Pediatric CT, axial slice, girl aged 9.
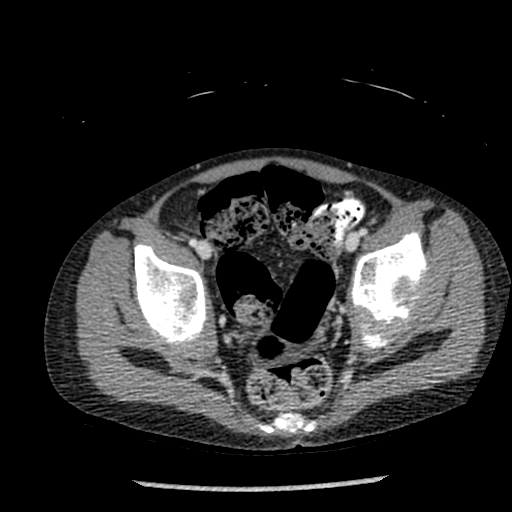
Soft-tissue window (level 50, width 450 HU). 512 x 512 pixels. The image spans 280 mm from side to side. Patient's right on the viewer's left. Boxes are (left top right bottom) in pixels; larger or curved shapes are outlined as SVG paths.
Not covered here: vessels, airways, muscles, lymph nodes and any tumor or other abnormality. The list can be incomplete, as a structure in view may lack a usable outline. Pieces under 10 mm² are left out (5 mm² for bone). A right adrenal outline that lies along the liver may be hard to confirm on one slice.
Anatomy:
The large intestine is at outline M270 163L289 166L318 180L324 186L328 202L340 196L357 198L362 202L364 211L360 220L342 238L334 262L338 274L337 292L313 337L289 355L254 367L250 364L249 353L257 327L234 319L222 303L214 279L215 252L200 235L196 201L218 180Z. Rectum: outline M298 355L318 356L329 366L332 384L327 396L320 403L306 408L268 409L253 404L246 394L245 387L250 373Z. The bones are at outline M139 244L150 246L159 259L169 264L184 268L193 265L203 269L202 277L206 288L205 319L201 330L192 339L169 342L145 318L136 290L134 249Z; (260 425 273 432); outline M283 414L297 415L302 420L305 426L314 422V427L310 431L299 429L296 433L288 429L279 428L274 423L276 419Z; outline M413 232L418 235L426 268L413 286L406 276L398 278L392 289L393 295L397 300L403 298L396 305L407 308L408 314L403 318L395 315L386 323L385 319H376L366 307L354 303L353 267L359 256L396 244L406 234Z; (363 334 386 347). Skin surface: outline M261 148L314 151L421 182L461 203L486 226L510 267V298L485 368L461 404L399 429L334 445L287 451H244L130 429L88 415L59 394L46 366L44 323L54 280L76 241L114 206L171 174L209 158Z.